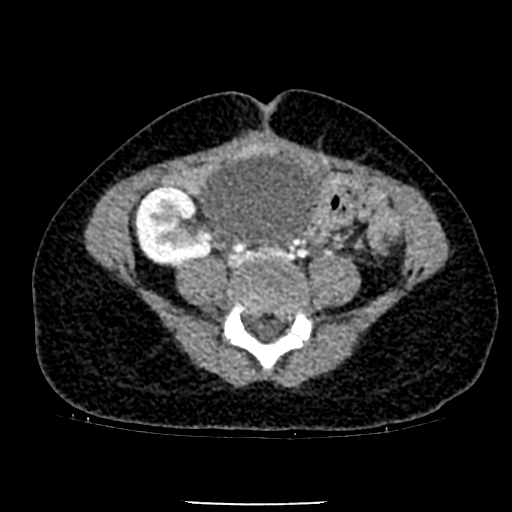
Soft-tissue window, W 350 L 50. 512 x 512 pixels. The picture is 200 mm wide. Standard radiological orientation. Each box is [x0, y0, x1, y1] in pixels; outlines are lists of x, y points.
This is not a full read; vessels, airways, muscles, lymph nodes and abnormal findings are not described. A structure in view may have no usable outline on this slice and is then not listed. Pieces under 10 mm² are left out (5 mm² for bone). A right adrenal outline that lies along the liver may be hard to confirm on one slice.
Axial CT, girl under 2 years old, with intravenous contrast.
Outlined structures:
| Label | Position |
|---|---|
| Right kidney | outline 163,187 181,190 194,202 197,209 195,215 190,219 184,219 182,224 195,239 209,244 210,249 205,255 179,264 163,264 152,260 143,251 137,229 138,208 147,194; 6.1 cm² |
| Small intestine | outline 261,139 273,140 316,160 332,164 333,167 316,184 313,172 300,159 280,152 259,152 231,158 213,168 204,177 197,195 193,195 174,185 164,184 160,180 160,176 165,173 202,164; 3.6 cm² |
| Urinary bladder | outline 258,154 288,156 312,174 314,195 305,227 294,240 277,245 222,241 211,233 202,217 200,200 204,183 220,166; 13.3 cm² |
| Large intestine | outline 335,171 354,174 387,193 387,205 395,209 402,223 400,245 390,256 381,258 370,252 366,240 368,226 355,217 350,224 329,231 317,231 312,227 320,185 328,173; 7.3 cm² |
| Bones | outline 236,306 242,308 239,312 239,318 243,329 262,345 274,344 286,336 291,331 298,312 310,322 309,336 306,340 302,341 300,347 285,351 270,367 266,368 253,353 244,347 233,344 224,333 225,323; outline 264,283 276,284 284,292 284,300 279,304 272,304 268,301 250,302 245,296 246,290 250,286 261,285 |
| Skin surface | outline 291,90 324,94 369,115 422,158 462,204 487,260 497,298 495,334 478,377 461,394 429,415 358,431 169,429 103,419 67,403 52,388 40,367 32,308 34,261 44,232 57,209 116,148 172,108 215,93 269,96 |